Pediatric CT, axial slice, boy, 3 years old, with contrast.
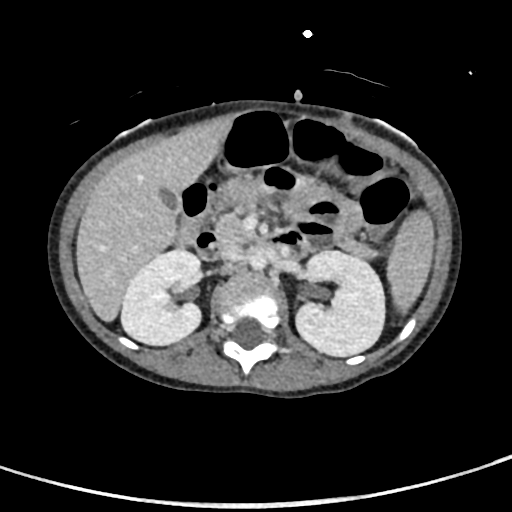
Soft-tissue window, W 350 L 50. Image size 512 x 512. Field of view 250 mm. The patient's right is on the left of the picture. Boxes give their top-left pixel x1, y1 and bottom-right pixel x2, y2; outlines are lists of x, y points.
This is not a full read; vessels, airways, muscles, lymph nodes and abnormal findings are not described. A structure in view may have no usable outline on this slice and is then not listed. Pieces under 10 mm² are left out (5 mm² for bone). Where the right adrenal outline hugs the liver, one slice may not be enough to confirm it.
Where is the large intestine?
At x1=171 y1=180 x2=217 y2=247; outline [255, 109, 279, 111, 288, 128, 303, 116, 331, 123, 358, 143, 381, 154, 389, 166, 405, 177, 413, 189, 413, 197, 384, 237, 387, 241, 395, 237, 386, 257, 380, 256, 380, 248, 369, 238, 355, 195, 337, 177, 295, 159, 287, 161, 297, 179, 296, 186, 289, 191, 267, 186, 262, 179, 263, 168, 228, 178, 223, 175, 216, 156, 232, 120]; x1=308 y1=200 x2=339 y2=216.
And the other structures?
Liver: outline [223, 119, 229, 119, 230, 123, 216, 153, 201, 171, 181, 189, 163, 183, 157, 185, 157, 195, 175, 222, 173, 236, 133, 274, 117, 314, 111, 321, 104, 320, 84, 290, 77, 261, 80, 224, 97, 184, 115, 164, 145, 146]
Right kidney: outline [178, 249, 187, 250, 198, 257, 202, 275, 194, 283, 179, 288, 169, 303, 171, 306, 185, 302, 196, 304, 202, 312, 201, 321, 185, 337, 168, 345, 138, 341, 124, 330, 121, 323, 122, 303, 128, 287, 147, 263]
Gallbladder: x1=158 y1=184 x2=180 y2=213
Duodenum: x1=194 y1=229 x2=222 y2=260; x1=261 y1=232 x2=278 y2=246
Small intestine: outline [258, 173, 266, 187, 279, 192, 295, 190, 298, 173, 302, 173, 354, 200, 359, 206, 363, 225, 353, 237, 374, 248, 377, 256, 366, 259, 332, 248, 316, 251, 304, 259, 287, 258, 273, 250, 280, 244, 277, 231, 289, 222, 283, 214, 258, 202, 227, 209, 214, 208, 220, 182, 238, 175]
Pancreas: x1=216 y1=214 x2=247 y2=243
Spinal canal: x1=232 y1=319 x2=264 y2=351
Left kidney: outline [324, 251, 342, 252, 362, 259, 374, 270, 381, 283, 385, 302, 383, 327, 376, 341, 360, 353, 349, 356, 323, 353, 307, 342, 296, 327, 296, 314, 304, 304, 311, 302, 326, 309, 335, 296, 338, 286, 334, 281, 315, 282, 306, 272, 308, 260]
Spleen: outline [418, 210, 424, 210, 431, 218, 433, 250, 424, 283, 414, 301, 402, 312, 398, 309, 390, 290, 387, 265, 401, 226]
Skeleton: x1=122 y1=339 x2=135 y2=348; outline [228, 342, 233, 342, 246, 351, 250, 351, 261, 344, 271, 344, 274, 347, 274, 349, 266, 358, 258, 360, 247, 371, 245, 371, 236, 359, 229, 356, 224, 351, 224, 346]; outline [263, 296, 270, 298, 276, 306, 275, 314, 277, 317, 277, 322, 272, 327, 264, 325, 254, 316, 242, 315, 237, 311, 237, 309, 240, 306]; x1=348 y1=356 x2=363 y2=364; x1=401 y1=321 x2=413 y2=337
Outer skin contour: outline [243, 100, 323, 106, 361, 114, 415, 143, 447, 181, 461, 224, 461, 261, 455, 287, 435, 328, 421, 346, 392, 371, 344, 391, 308, 397, 175, 389, 143, 379, 107, 359, 82, 336, 60, 304, 48, 267, 48, 228, 58, 197, 70, 177, 104, 145, 128, 136, 160, 116, 218, 102]